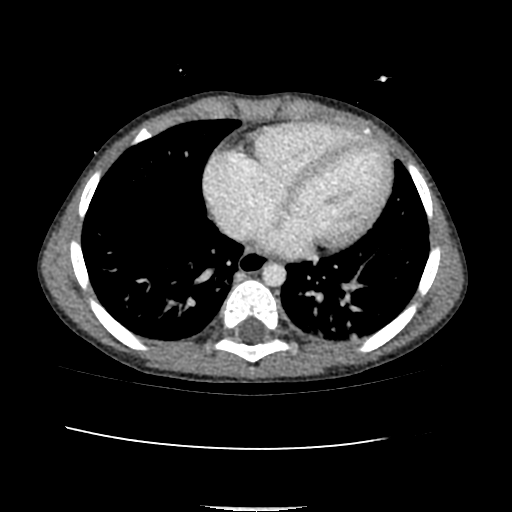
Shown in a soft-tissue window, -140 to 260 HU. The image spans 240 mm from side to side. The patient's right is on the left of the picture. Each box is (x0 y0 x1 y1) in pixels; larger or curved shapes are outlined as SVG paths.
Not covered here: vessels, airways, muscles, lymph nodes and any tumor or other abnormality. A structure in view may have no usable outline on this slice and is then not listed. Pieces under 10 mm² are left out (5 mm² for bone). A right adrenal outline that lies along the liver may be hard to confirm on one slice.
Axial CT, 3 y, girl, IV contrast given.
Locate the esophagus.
Outline M250 251L259 252L269 258V262L260 271L246 273L240 269L238 264L240 258Z.
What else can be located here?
Right lung: outline M201 120H235L238 123L205 158L199 187L204 215L219 234L242 247L241 253L231 276L222 281L228 289L219 308L198 331L168 336L159 332L145 335L115 317L100 300L82 250L84 221L98 185L127 150L175 126Z with a hole M209 265L218 268V278L214 282L212 277L191 290L197 305L177 320L175 308L157 320L155 316L161 310L165 295L175 299L182 297V289L172 287L169 282L177 279L188 285Z with a hole M143 275L152 279L147 295L144 294L146 285L133 281Z
Heart: outline M278 120H317L346 126L375 138L389 154L391 183L381 209L357 238L329 254L313 258L275 255L229 235L208 210L203 179L216 148L240 128Z
Vertebral canal: (240 318 263 341)
Left lung: outline M398 163L415 187L427 223V256L413 292L407 300L384 295L390 302L387 309L375 307V317H366L357 327L348 316L343 319L336 316V311L325 304L326 295L321 289L298 288L295 295L307 298L312 305L310 319L296 322L284 308L282 288L288 282L295 284L302 280V276L294 274L290 268L299 264H307L313 271L315 277L312 281L316 286L327 280L338 288L339 291L334 289L332 295L343 309V314L359 320V316L366 313V308L358 304L352 295L357 290L372 286L370 281H361L360 278L366 264L386 241L377 244L367 257L355 263L356 270L346 279L336 274L340 271L336 258L355 248L381 218L394 191Z
Bone: outline M72 242H75L79 246L87 272V283L84 288L77 280L71 262L70 247Z; (79 173 99 215); outline M92 300L125 328L145 347V349H135L130 347L109 332L94 313L91 307Z; (135 128 150 141); outline M224 339L238 344H245L249 346L265 344L278 340L286 344L288 347L284 350L269 353L255 361H250L230 351L218 349L216 347V344Z; outline M248 280L257 282L266 288L275 301L277 322L274 328H269L252 313L248 314L233 327H228L225 324L224 311L231 293L238 285Z; outline M412 306H415V311L408 322L394 336L383 344L369 351H362L360 349L368 339Z; outline M411 165L419 172L429 190L432 201V211L430 216L425 209L422 199L412 178V175L410 173L409 166Z; outline M436 248L439 249L440 253L438 268L431 285L423 294L419 288L420 281L430 254Z
Body surface (skin): outline M211 91L246 94L302 92L325 96L374 115L403 138L433 181L453 222L465 259L467 280L463 298L437 332L387 363L340 379L296 384H205L137 371L107 355L62 321L42 289L38 260L48 230L72 188L97 152L132 120L169 102Z